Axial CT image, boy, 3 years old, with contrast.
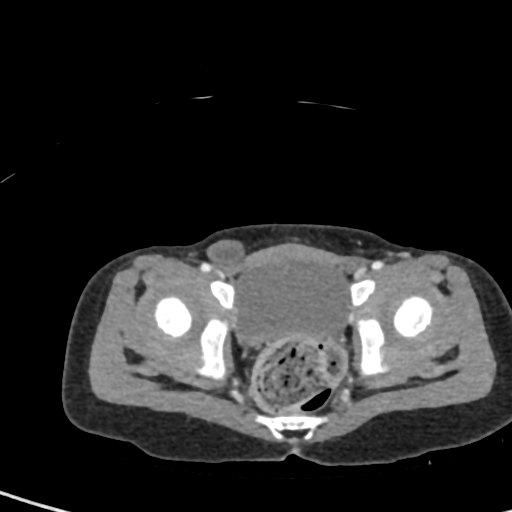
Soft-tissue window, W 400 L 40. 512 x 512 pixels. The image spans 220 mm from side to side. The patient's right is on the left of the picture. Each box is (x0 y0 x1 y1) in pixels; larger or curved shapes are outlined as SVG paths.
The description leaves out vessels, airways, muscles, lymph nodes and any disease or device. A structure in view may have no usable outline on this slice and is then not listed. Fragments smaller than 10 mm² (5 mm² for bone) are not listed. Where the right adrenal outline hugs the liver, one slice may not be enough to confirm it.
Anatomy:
Head of the right femur: outline M167 298H174L180 301L186 307L189 313V325L187 329L181 334L174 335L169 333L158 322L156 316V306L162 300Z
Gonad: outline M222 240L239 241L244 249L243 256L239 260L229 263L212 261L208 257L207 250L213 244Z
Bladder: outline M293 256L328 264L344 275L349 295L344 328L330 337L289 333L250 341L240 336L234 323L238 281L251 268Z
Rectum: outline M294 335L326 338L342 346L349 358L347 371L319 411L304 416L271 414L258 407L252 398V370L264 347L280 338Z
Head of the left femur: outline M413 297L421 298L424 300L429 305L430 314L426 324L419 332L413 335H407L402 333L396 327L395 316L400 306L406 300Z
Remaining bones: outline M211 320H217L224 324L226 327L221 348V358L223 361L224 370L223 374L220 377H214L211 375L201 373L199 371L205 364L203 358L204 353L202 350L201 337Z; (211 281 233 308); outline M259 416L271 419L281 416H305L311 418H320L322 420L317 425L319 431L318 433L316 436L312 438H306L307 430L299 426L294 429L275 428V431L281 436L276 437L272 430L266 424L257 420Z; (351 280 374 305); outline M361 320H375L379 325L383 336V342L379 347L380 365L384 369L382 371H378L375 373H365L362 369L361 364L363 347L362 338L359 330V322Z
Body surface (skin): outline M262 223L356 228L399 244L452 252L486 270L510 296V426L463 447L387 464L355 467L324 466L300 459L216 464L169 461L78 427L64 408L62 372L72 317L80 295L93 275L113 259L134 250L184 244L227 228Z